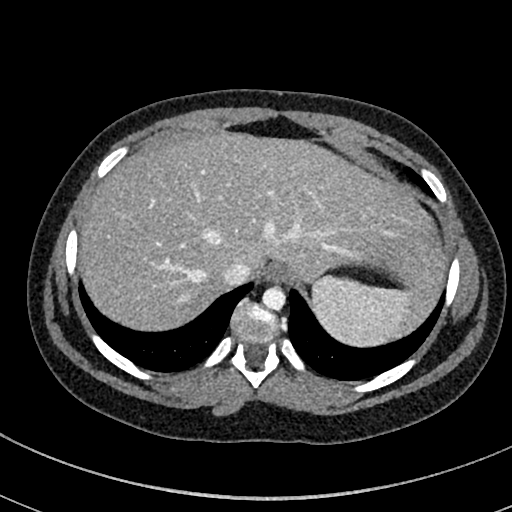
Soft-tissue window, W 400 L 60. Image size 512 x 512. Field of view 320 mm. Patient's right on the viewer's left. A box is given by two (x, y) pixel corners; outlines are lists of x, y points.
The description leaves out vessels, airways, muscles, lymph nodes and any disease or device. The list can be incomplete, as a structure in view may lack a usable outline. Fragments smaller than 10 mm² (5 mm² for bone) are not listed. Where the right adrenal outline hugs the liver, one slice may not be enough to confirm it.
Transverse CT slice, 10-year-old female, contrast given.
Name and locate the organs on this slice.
Liver: outline (224, 133) (310, 140) (415, 197) (435, 221) (444, 252) (439, 297) (419, 326) (403, 337) (398, 336) (412, 308) (411, 293) (403, 283) (377, 268) (353, 264) (336, 266) (308, 284) (290, 274) (284, 263) (275, 260) (265, 262) (251, 280) (224, 292) (197, 316) (178, 327) (159, 331) (139, 330) (122, 325) (102, 313) (86, 291) (78, 259) (82, 222) (101, 180) (127, 157) (138, 152) (178, 140)
Right lung: outline (247, 284) (250, 289) (231, 310) (225, 330) (213, 348) (198, 361) (175, 371) (157, 371) (145, 367) (117, 351) (96, 330) (81, 299) (82, 289) (91, 305) (110, 322) (134, 332) (156, 334) (177, 330) (193, 322) (221, 296)
Vertebral canal: (244, 342)-(266, 367)
Esophagus: (263, 263)-(285, 283)
Left lung: outline (291, 291) (299, 295) (319, 327) (330, 338) (344, 346) (361, 350) (387, 346) (407, 338) (437, 308) (439, 309) (425, 338) (402, 361) (366, 377) (339, 379) (317, 371) (292, 344) (288, 330); outline (408, 171) (415, 173) (422, 180) (427, 188) (424, 188) (418, 182) (416, 182) (411, 177)
Spleen: outline (324, 275) (344, 277) (376, 288) (405, 290) (409, 294) (410, 305) (396, 337) (380, 345) (356, 347) (328, 334) (316, 318) (310, 291) (312, 285)
Bone: (65, 231)-(77, 272); outline (94, 336) (97, 336) (110, 348) (131, 362) (139, 371) (146, 374) (148, 377) (137, 377) (110, 361) (96, 346) (93, 340); outline (120, 148) (124, 148) (126, 150) (123, 156) (105, 174) (100, 176) (98, 174) (98, 169) (101, 163) (111, 153); outline (226, 338) (230, 339) (229, 350) (219, 361) (207, 366) (206, 363) (208, 359) (221, 342); outline (240, 344) (243, 348) (243, 356) (245, 360) (244, 367) (248, 371) (256, 373) (261, 372) (265, 369) (264, 364) (268, 356) (269, 347) (272, 344) (275, 345) (275, 354) (278, 359) (278, 362) (276, 366) (261, 380) (257, 387) (254, 387) (252, 383) (232, 362) (232, 358) (236, 354) (238, 346); (249, 306)-(273, 322); outline (284, 340) (287, 340) (290, 343) (293, 351) (303, 366) (302, 369) (298, 369) (295, 367) (282, 351); outline (411, 360) (413, 361) (413, 363) (410, 368) (403, 375) (392, 382) (367, 391) (358, 391) (356, 389) (358, 386) (370, 382) (384, 372) (391, 370); outline (423, 170) (433, 174) (442, 185) (445, 192) (445, 199) (443, 201) (438, 198) (424, 178) (422, 174); (446, 260)-(459, 303)
Body surface (skin): outline (234, 88) (330, 94) (390, 110) (420, 128) (444, 152) (475, 196) (498, 241) (508, 295) (499, 335) (487, 362) (472, 383) (442, 410) (407, 427) (349, 443) (305, 445) (270, 441) (185, 441) (142, 431) (95, 411) (76, 398) (44, 361) (28, 317) (28, 264) (40, 220) (70, 166) (106, 127) (138, 108) (176, 96)